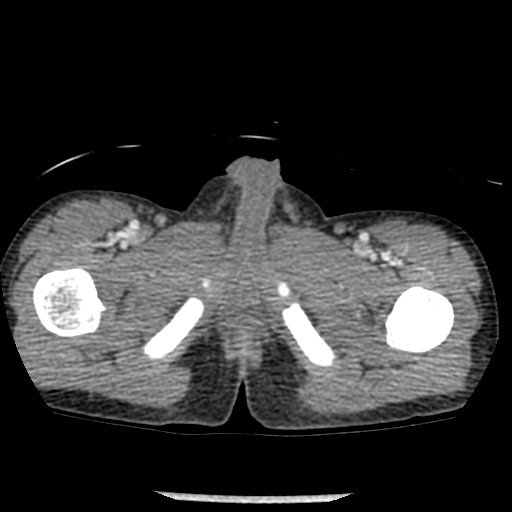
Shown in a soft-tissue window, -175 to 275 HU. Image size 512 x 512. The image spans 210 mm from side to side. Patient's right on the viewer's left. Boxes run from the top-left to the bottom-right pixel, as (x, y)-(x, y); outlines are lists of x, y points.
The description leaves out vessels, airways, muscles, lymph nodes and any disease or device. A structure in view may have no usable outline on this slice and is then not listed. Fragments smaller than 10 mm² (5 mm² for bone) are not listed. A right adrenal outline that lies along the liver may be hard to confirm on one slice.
Axial CT, male aged 6, IV and oral contrast given.
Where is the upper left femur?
Outline (414, 286) (443, 296) (452, 308) (451, 327) (444, 339) (434, 347) (419, 352) (389, 345) (385, 326) (397, 300) (405, 291); area 5.7 cm².
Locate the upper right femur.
Outline (72, 269) (81, 269) (88, 274) (96, 296) (105, 308) (99, 313) (99, 321) (94, 330) (62, 336) (50, 331) (41, 322) (36, 310) (34, 292) (36, 284) (44, 275); area 6.2 cm².
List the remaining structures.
- Remaining bones: outline (190, 298) (196, 298) (202, 303) (203, 309) (201, 315) (187, 334) (171, 351) (162, 357) (151, 358) (144, 352) (144, 347) (172, 320); (278, 283)-(288, 296); outline (293, 303) (297, 303) (299, 305) (312, 327) (333, 353) (334, 357) (330, 365) (319, 365) (312, 362) (301, 349) (293, 334) (285, 324) (282, 313)
- Body surface (skin): outline (247, 156) (273, 162) (293, 184) (330, 211) (425, 212) (452, 222) (471, 238) (491, 277) (498, 329) (488, 361) (462, 403) (445, 413) (428, 417) (322, 430) (273, 429) (245, 413) (237, 413) (208, 427) (135, 428) (71, 417) (49, 404) (21, 357) (1, 306) (4, 302) (1, 251) (22, 224) (49, 199) (77, 190) (119, 191) (160, 204) (179, 205) (231, 163)